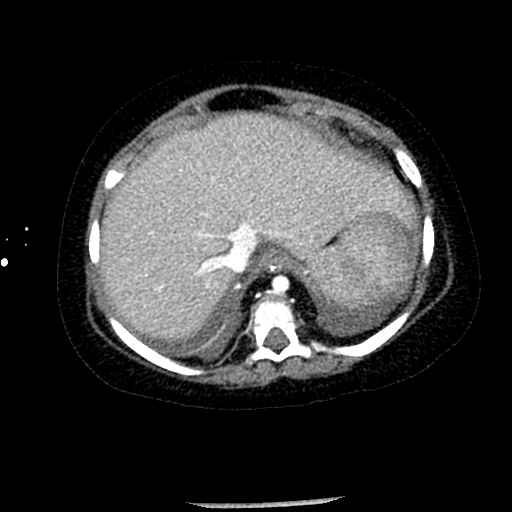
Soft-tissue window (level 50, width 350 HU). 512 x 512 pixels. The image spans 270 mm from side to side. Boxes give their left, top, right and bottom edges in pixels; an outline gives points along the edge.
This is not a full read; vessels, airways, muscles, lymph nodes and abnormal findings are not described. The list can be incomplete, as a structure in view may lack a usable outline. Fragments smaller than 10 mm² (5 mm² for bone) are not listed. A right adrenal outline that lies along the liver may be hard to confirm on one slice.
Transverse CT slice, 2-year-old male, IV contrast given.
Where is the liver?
Outline (236, 115) (263, 115) (293, 122) (311, 130) (336, 150) (391, 176) (412, 200) (416, 214) (415, 236) (409, 237) (391, 217) (369, 213) (347, 221) (313, 254) (298, 257) (257, 231) (244, 216) (238, 216) (233, 228) (211, 235) (225, 240) (227, 249) (204, 257) (192, 274) (195, 278) (219, 270) (236, 274) (205, 322) (187, 337) (151, 337) (129, 324) (114, 308) (106, 292) (102, 269) (102, 229) (106, 209) (123, 182) (171, 138) (212, 120).
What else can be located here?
Spinal canal: left=266, top=329, right=287, bottom=349
Esophagus: left=264, top=255, right=285, bottom=273
Spleen: outline (359, 219) (388, 220) (401, 228) (407, 243) (409, 276) (404, 289) (387, 303) (365, 309) (349, 309) (330, 300) (307, 270) (314, 256) (337, 245) (351, 224)
Bones: left=89, top=222, right=99, bottom=262; left=105, top=170, right=122, bottom=187; outline (112, 320) (116, 321) (137, 340) (164, 358) (184, 368) (198, 371) (199, 373) (184, 374) (167, 369) (150, 361) (131, 348) (118, 335) (112, 325); outline (266, 302) (274, 304) (280, 303) (288, 309) (291, 316) (290, 321) (294, 326) (293, 331) (297, 338) (297, 342) (300, 346) (309, 349) (310, 353) (308, 356) (293, 354) (277, 361) (267, 357) (258, 359) (254, 359) (252, 357) (260, 347) (256, 341) (256, 334) (254, 330) (254, 328) (259, 325) (255, 321) (255, 314) (260, 305) with a hole (274, 325) (279, 326) (290, 340) (290, 344) (278, 355) (261, 345) (268, 330); outline (405, 314) (406, 316) (404, 321) (392, 335) (376, 348) (363, 355) (354, 356) (343, 353) (337, 354) (325, 350) (316, 351) (313, 349) (311, 345) (313, 341) (321, 344) (330, 350) (335, 348) (355, 346) (364, 342); outline (400, 151) (404, 153) (416, 167) (420, 176) (419, 185) (415, 184) (410, 179) (400, 164) (397, 155); left=423, top=218, right=433, bottom=262
Skin surface: outline (237, 60) (297, 62) (340, 70) (367, 80) (404, 105) (426, 128) (442, 152) (471, 225) (479, 259) (480, 293) (475, 315) (464, 335) (417, 375) (387, 387) (308, 405) (245, 410) (206, 409) (120, 391) (98, 378) (73, 348) (60, 315) (56, 272) (63, 213) (85, 151) (112, 114) (140, 92) (195, 66)